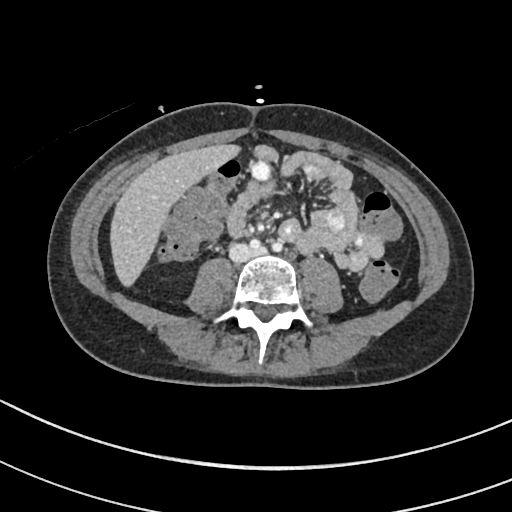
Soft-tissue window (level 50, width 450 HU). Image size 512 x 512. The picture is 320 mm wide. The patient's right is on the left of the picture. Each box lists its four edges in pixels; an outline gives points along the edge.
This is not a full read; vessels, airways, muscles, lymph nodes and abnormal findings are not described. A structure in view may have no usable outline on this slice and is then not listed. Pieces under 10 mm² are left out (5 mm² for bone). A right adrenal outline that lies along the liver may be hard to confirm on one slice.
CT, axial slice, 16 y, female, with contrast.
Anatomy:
[{"structure": "liver", "location": ["outline (223, 144) (241, 148) (176, 199) (163, 220) (147, 262) (133, 283) (125, 286) (114, 268) (110, 228) (115, 208) (126, 188) (141, 172) (163, 158)"], "area": "27.4 cm²"},
{"structure": "large intestine", "location": ["outline (232, 158) (239, 160) (241, 175) (235, 187) (225, 196) (229, 210) (220, 235) (214, 240) (202, 243) (196, 259) (158, 262) (155, 257) (156, 248) (162, 241) (162, 228) (175, 203) (191, 186)", "outline (376, 258) (383, 258) (387, 260) (393, 267) (400, 270) (401, 276) (398, 282) (386, 292) (383, 298) (375, 303) (369, 303) (363, 298) (357, 287) (364, 275) (364, 269) (366, 265)", "outline (371, 189) (381, 190) (391, 197) (393, 207) (403, 221) (403, 230) (399, 238) (390, 239) (375, 237) (367, 235) (360, 230) (358, 224) (362, 202) (365, 193)"], "area": "30.6 cm²"},
{"structure": "small intestine", "location": ["outline (259, 145) (273, 148) (280, 157) (308, 150) (347, 168) (353, 175) (356, 227) (366, 236) (383, 241) (383, 255) (372, 257) (354, 272) (340, 269) (325, 246) (303, 254) (293, 243) (279, 236) (277, 229) (283, 221) (294, 217) (301, 229) (306, 230) (311, 225) (311, 210) (332, 207) (329, 193) (333, 185) (326, 180) (310, 184) (301, 167) (288, 177) (279, 176) (274, 191) (251, 205) (246, 221) (247, 236) (230, 235) (227, 224) (230, 210) (246, 187) (250, 177) (249, 161) (254, 148)"], "area": "33.1 cm²"},
{"structure": "bones", "location": ["outline (241, 308) (250, 310) (260, 321) (264, 323) (271, 320) (277, 314) (284, 312) (293, 312) (300, 308) (309, 323) (308, 324) (301, 319) (295, 318) (291, 321) (287, 328) (276, 329) (268, 338) (265, 350) (260, 359) (260, 340) (257, 332) (251, 326) (241, 327) (238, 323) (237, 318) (233, 315) (223, 318) (217, 322) (214, 321) (216, 318) (220, 318) (232, 309) (238, 310)", "outline (262, 256) (280, 258) (292, 267) (295, 273) (298, 293) (297, 303) (262, 303) (252, 300) (235, 301) (236, 289) (243, 269) (249, 262)"]},
{"structure": "skin surface", "location": ["outline (208, 102) (234, 102) (252, 107) (307, 104) (336, 112) (388, 142) (437, 187) (463, 227) (473, 263) (473, 302) (469, 318) (460, 337) (445, 355) (420, 373) (400, 381) (368, 387) (207, 387) (155, 381) (123, 373) (95, 359) (70, 336) (54, 307) (46, 269) (50, 231) (64, 197) (107, 150) (137, 128) (163, 114)"]}]